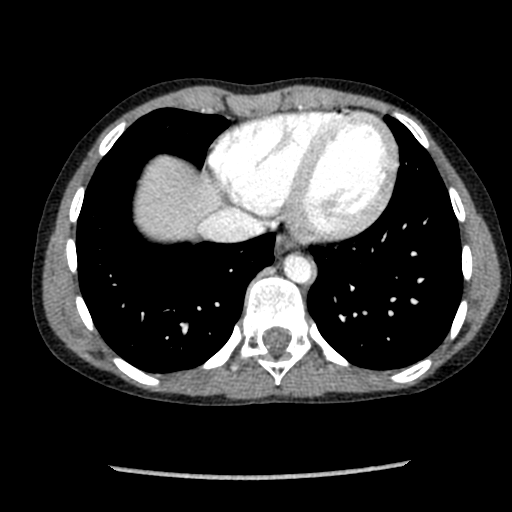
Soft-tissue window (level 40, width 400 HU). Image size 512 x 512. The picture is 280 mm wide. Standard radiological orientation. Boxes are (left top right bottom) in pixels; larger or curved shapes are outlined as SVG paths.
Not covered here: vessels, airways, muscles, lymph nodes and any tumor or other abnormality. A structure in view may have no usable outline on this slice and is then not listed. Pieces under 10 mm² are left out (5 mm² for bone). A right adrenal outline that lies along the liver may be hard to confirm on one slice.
CT, axial slice, boy aged 12, IV and oral contrast given.
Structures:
Vertebral canal: outline M273 329H282L289 336L288 346L282 352L279 353H275L268 350L264 345L263 340L265 334Z
Right lung: outline M162 108L221 116L228 125L211 141L201 164L171 152H157L143 163L129 199V218L135 232L154 247L194 246L202 242L239 244L270 234L273 237V260L248 282L241 311L231 333L212 355L185 369L147 371L117 353L94 323L80 289L76 240L84 196L98 165L128 128L143 116Z with a hole M186 320L190 325L183 335L179 323Z
Left lung: outline M388 117L402 124L425 150L447 192L459 235L461 294L447 332L430 352L400 367L376 369L351 362L325 339L308 308V294L320 275L311 250L347 247L354 251L356 238L376 222L392 198L400 168V147L386 122Z
Heart: outline M320 110L352 111L374 116L390 132L397 151L393 185L379 215L360 231L325 242L303 239L244 215L221 193L208 166L210 146L226 130L267 115Z
Esophagus: (275 235 291 253)
Liver: outline M157 156H168L187 164L211 184L221 201L219 208L198 222V239H155L144 233L136 222L135 204L142 176L149 163Z
Bone: (66 240 76 271); (69 188 83 221); (76 297 92 329); outline M121 123L124 124L123 130L109 149L104 154H101L99 151V147L102 140L115 127Z; outline M116 358L124 361L146 375L156 379L158 381L157 383L153 385L145 384L130 377L116 365L114 361Z; outline M235 326H237L239 329L240 339L231 351L227 359L221 365L211 368H205L204 365L206 362L217 353L229 340L234 331Z; outline M271 276L283 278L297 288L307 329L314 324L321 337L346 361V365L328 359L308 330L306 337L309 348L284 373L277 384L274 376L259 360L278 362L291 358L292 354L287 351L292 338L291 332L279 325L267 328L262 334L266 353L242 355L241 350L246 341L243 322L247 314L250 290L256 282Z; outline M425 360H429V367L416 378L405 382L395 381L392 378L396 374Z; outline M397 113L410 119L421 129L428 142L427 147L424 146L416 138L411 130L395 115Z; (450 188 465 220); (451 301 466 337); (462 246 472 278)
Body surface (skin): outline M304 77L362 82L398 96L431 119L475 170L495 209L510 250L511 264L510 298L497 327L481 351L452 376L412 394L349 403L238 406L188 405L134 396L97 383L60 361L44 342L36 324L31 294L32 263L44 205L58 174L80 139L117 104L159 82L209 78L251 84Z